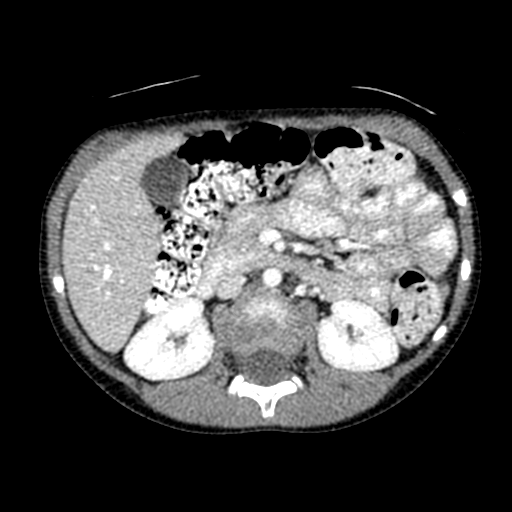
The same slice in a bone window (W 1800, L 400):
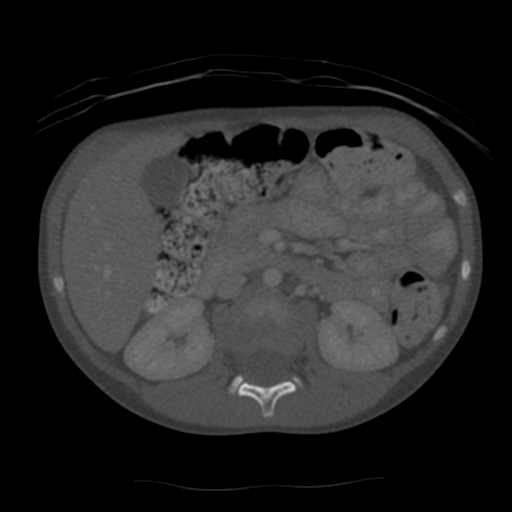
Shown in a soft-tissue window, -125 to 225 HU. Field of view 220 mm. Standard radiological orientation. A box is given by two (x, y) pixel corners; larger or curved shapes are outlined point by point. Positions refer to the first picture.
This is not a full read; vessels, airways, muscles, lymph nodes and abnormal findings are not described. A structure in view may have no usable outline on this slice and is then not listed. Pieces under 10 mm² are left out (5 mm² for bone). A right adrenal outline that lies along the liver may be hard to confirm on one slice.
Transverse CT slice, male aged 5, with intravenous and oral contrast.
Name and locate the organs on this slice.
Liver: outline (162, 133) (178, 135) (178, 146) (151, 158) (138, 177) (154, 223) (154, 258) (148, 287) (125, 341) (111, 352) (100, 347) (89, 335) (70, 299) (63, 267) (68, 208) (84, 178) (101, 159) (128, 142); about 27.3 cm² on this slice
Right kidney: outline (185, 297) (195, 297) (203, 304) (213, 335) (210, 359) (199, 371) (185, 377) (149, 380) (138, 375) (124, 362) (125, 347) (143, 324); about 10.1 cm² on this slice
Gallbladder: outline (163, 157) (171, 157) (179, 160) (186, 168) (180, 197) (177, 203) (170, 207) (154, 203) (145, 194) (141, 186) (141, 178) (146, 165); about 3.3 cm² on this slice
Large intestine: outline (261, 121) (302, 128) (309, 137) (309, 160) (284, 196) (233, 209) (209, 247) (193, 291) (176, 297) (156, 313) (150, 313) (145, 301) (158, 252) (158, 222) (153, 210) (176, 208) (182, 202) (189, 175) (187, 163) (176, 151) (187, 136); outline (336, 125) (367, 128) (408, 148) (419, 160) (421, 179) (416, 184) (380, 186) (358, 199) (343, 195) (332, 185) (312, 147) (312, 136) (316, 131); outline (410, 267) (418, 269) (433, 281) (441, 277) (449, 278) (451, 289) (441, 318) (428, 337) (420, 343) (405, 346) (390, 323) (389, 312) (393, 280) (402, 270); about 43.6 cm² on this slice
Duodenum: outline (257, 250) (267, 250) (286, 255) (294, 262) (294, 266) (290, 270) (284, 270) (273, 265) (266, 265) (228, 275) (218, 282) (211, 297) (198, 297) (198, 287) (211, 256) (224, 253) (232, 256) (246, 257); about 3.6 cm² on this slice
Pancreas: outline (235, 230) (247, 231) (252, 233) (254, 236) (251, 249) (246, 255) (233, 254) (224, 250) (221, 247) (222, 241) (225, 236) (229, 232); about 1.2 cm² on this slice
Small intestine: outline (309, 169) (318, 170) (331, 190) (350, 202) (393, 188) (418, 187) (439, 196) (457, 230) (457, 245) (450, 266) (437, 276) (431, 276) (414, 265) (400, 268) (387, 287) (387, 309) (381, 311) (356, 297) (326, 293) (296, 274) (300, 264) (324, 269) (343, 268) (352, 253) (383, 250) (380, 244) (347, 237) (308, 239) (269, 227) (229, 227) (230, 220) (239, 210) (286, 198) (300, 175); about 27.8 cm² on this slice
Spinal canal: outline (258, 350) (277, 352) (285, 359) (287, 368) (285, 374) (279, 380) (269, 384) (258, 384) (247, 379) (244, 374) (244, 362) (251, 354)
Left kidney: outline (339, 299) (363, 302) (385, 319) (399, 348) (398, 358) (392, 365) (360, 371) (334, 367) (324, 361) (318, 346) (317, 327) (319, 321) (328, 315) (332, 302); about 8.6 cm² on this slice
Skeleton: (53, 276)-(63, 292); outline (239, 375) (243, 378) (245, 382) (264, 387) (269, 387) (282, 381) (292, 381) (292, 378) (295, 376) (298, 378) (301, 385) (300, 386) (297, 384) (295, 391) (281, 396) (275, 403) (273, 414) (265, 417) (262, 414) (261, 406) (253, 398) (248, 396) (239, 396) (236, 392) (231, 393) (229, 391) (233, 380); (434, 326)-(445, 340); (453, 190)-(465, 205); (461, 260)-(470, 279)
Outer skin contour: outline (306, 106) (383, 106) (401, 110) (424, 123) (458, 164) (475, 199) (481, 236) (479, 288) (459, 338) (439, 366) (411, 394) (366, 421) (338, 430) (203, 434) (168, 427) (131, 411) (103, 391) (76, 364) (60, 342) (44, 304) (38, 265) (39, 232) (44, 201) (54, 177) (85, 138) (111, 124) (194, 110)